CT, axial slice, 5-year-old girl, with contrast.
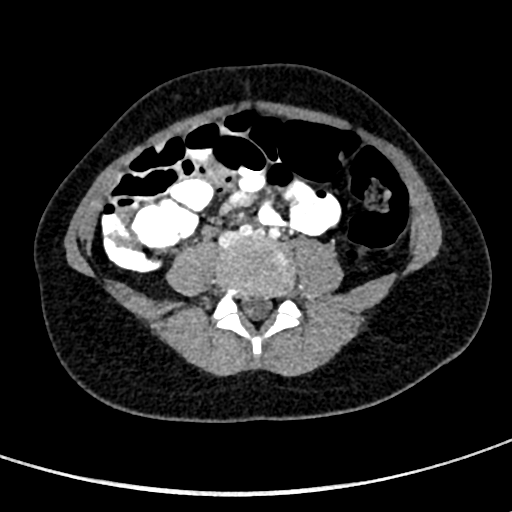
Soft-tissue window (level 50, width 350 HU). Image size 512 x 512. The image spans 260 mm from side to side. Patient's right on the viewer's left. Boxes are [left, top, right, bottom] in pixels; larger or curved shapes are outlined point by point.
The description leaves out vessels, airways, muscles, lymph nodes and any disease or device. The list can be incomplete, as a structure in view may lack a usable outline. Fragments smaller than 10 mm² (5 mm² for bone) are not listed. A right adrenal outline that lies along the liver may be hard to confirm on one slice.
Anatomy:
- Large bowel: outline 120,197 138,197 143,200 131,219 130,227 137,241 161,258 162,264 157,269 148,272 129,271 113,263 105,254 102,245 102,211 107,201; outline 292,117 351,128 390,159 407,186 411,202 409,225 397,245 374,251 352,243 345,233 346,225 352,215 365,206 349,192 346,183 342,179 331,186 310,183 281,160 278,155 280,131 283,122; area 32.4 cm²
- Small bowel: outline 246,107 282,117 276,137 276,158 299,181 326,190 339,200 342,212 338,224 326,233 312,234 265,225 253,217 251,207 223,217 206,210 191,236 177,247 153,248 141,242 134,232 133,223 146,198 133,194 108,196 126,163 151,144; [343, 245, 360, 260]; area 48.2 cm²
- Bone: outline 228,293 231,293 231,298 236,307 237,316 245,331 245,334 240,334 231,329 221,327 218,324 215,317 215,312 218,305; [252, 338, 260, 351]; outline 285,302 291,302 297,308 299,313 297,322 290,327 286,327 274,333 269,333 268,332 276,319 280,307
- Body surface (skin): outline 261,63 303,64 351,82 380,103 424,148 462,196 483,234 491,265 491,291 483,321 469,345 444,367 396,397 353,413 297,421 210,424 155,421 115,411 90,397 67,376 46,338 34,269 34,239 42,214 71,169 118,117 145,93 167,80 195,70